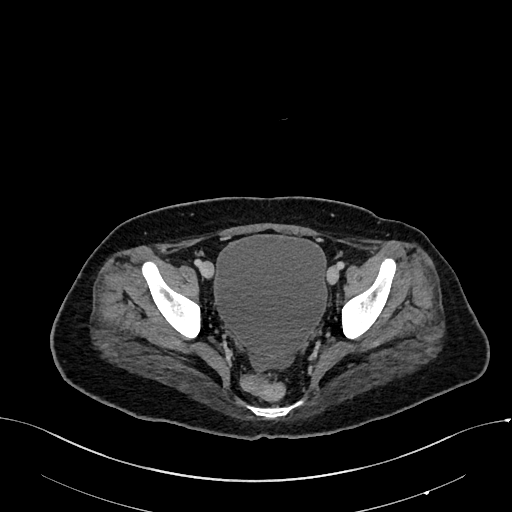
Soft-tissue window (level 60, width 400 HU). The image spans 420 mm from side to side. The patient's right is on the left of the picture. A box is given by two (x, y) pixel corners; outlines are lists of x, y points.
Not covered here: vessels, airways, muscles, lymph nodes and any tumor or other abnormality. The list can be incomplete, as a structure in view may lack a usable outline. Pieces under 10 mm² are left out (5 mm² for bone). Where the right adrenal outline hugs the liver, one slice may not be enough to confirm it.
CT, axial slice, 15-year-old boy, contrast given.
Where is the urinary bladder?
Outline (256, 234) (305, 238) (316, 243) (326, 257) (323, 278) (327, 297) (323, 314) (299, 349) (280, 359) (261, 357) (247, 349) (225, 324) (214, 298) (219, 253) (229, 243); 77.3 cm².
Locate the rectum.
At (240, 373)-(286, 402); 6.3 cm².
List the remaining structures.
- Bones: outline (146, 262) (152, 262) (156, 266) (162, 279) (172, 290) (199, 306) (200, 328) (194, 337) (189, 338) (180, 333) (158, 309) (142, 273) (142, 267); outline (298, 402) (300, 403) (292, 407) (284, 415) (277, 415) (274, 417) (258, 415) (248, 407) (250, 406) (264, 409) (285, 408) (293, 406); outline (387, 258) (395, 263) (395, 272) (385, 303) (374, 322) (363, 333) (355, 338) (349, 338) (343, 332) (342, 308) (352, 298) (363, 293) (373, 284) (382, 262)
- Skin surface: outline (224, 196) (309, 196) (336, 200) (408, 224) (422, 232) (455, 273) (485, 333) (489, 360) (483, 373) (464, 385) (394, 415) (329, 435) (301, 439) (238, 439) (165, 421) (148, 421) (101, 403) (71, 386) (54, 362) (50, 333) (68, 291) (96, 247) (117, 226) (145, 212)